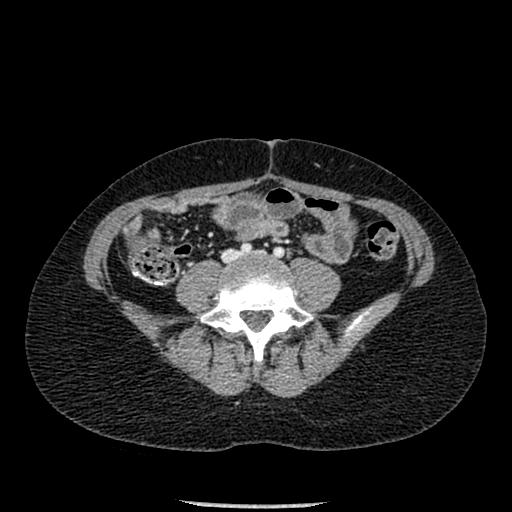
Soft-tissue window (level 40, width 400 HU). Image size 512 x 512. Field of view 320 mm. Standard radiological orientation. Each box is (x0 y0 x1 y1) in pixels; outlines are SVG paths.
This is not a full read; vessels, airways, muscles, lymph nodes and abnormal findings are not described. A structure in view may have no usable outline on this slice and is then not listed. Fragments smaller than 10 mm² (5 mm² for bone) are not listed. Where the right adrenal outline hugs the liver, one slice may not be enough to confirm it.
Pediatric CT, axial slice, 11 y, male, contrast-enhanced.
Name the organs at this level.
Small bowel and large bowel.
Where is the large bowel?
Outline M137 226L147 228L172 251L179 268V274L174 281L169 283H149L139 278L133 272L126 257L125 240Z; outline M375 220H387L394 225L397 231V246L393 255L388 259H377L373 257L367 249L364 230L368 224Z.
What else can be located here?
Small bowel: (123 213 143 232); outline M272 188L292 190L302 197L332 198L347 206L355 222V232L352 251L345 263L331 265L306 250L303 236L324 230L319 220L306 212L286 220L289 227L286 235L243 239L213 221L214 206L211 203L190 204L173 214L153 209L170 201L242 191L261 194Z; outline M181 243H191L193 246V251L183 258L178 257L172 249L174 245Z
Bone: outline M258 280L277 289L287 287L292 290L295 303L311 316L302 325L292 324L284 331L274 332L264 344L260 361L254 357L253 346L243 329L230 332L201 319L219 302L222 290L234 293Z with a hole M244 309H270L274 315L261 331L254 332L239 316Z
Body surface (skin): outline M213 138L301 139L348 150L398 176L442 218L473 270L487 320L485 350L477 375L460 402L445 417L413 437L362 449L307 451L259 443L220 451H170L96 435L62 415L46 400L28 367L24 334L32 288L48 256L75 218L118 178L168 150Z